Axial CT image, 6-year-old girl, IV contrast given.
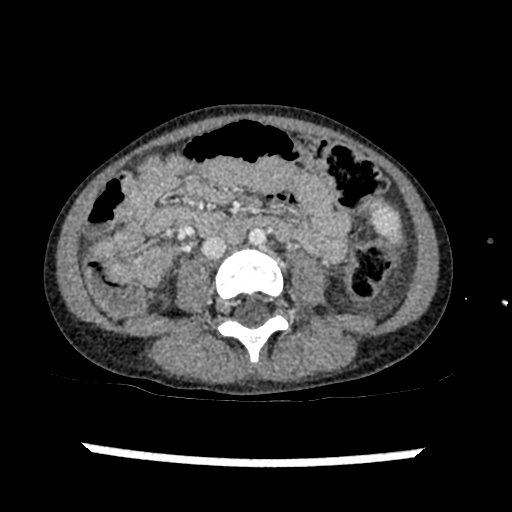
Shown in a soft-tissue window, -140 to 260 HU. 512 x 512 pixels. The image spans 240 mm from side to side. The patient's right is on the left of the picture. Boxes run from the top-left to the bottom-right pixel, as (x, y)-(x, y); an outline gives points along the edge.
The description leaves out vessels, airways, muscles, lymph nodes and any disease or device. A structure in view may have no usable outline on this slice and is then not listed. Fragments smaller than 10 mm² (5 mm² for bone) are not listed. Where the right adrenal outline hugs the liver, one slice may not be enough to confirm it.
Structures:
| Structure | Location |
|---|---|
| Small intestine | outline (240, 118) (259, 120) (286, 130) (318, 166) (333, 204) (351, 216) (348, 252) (341, 263) (331, 264) (316, 259) (293, 239) (280, 242) (274, 228) (266, 224) (250, 227) (246, 239) (239, 244) (229, 243) (217, 233) (200, 236) (190, 224) (166, 227) (163, 237) (174, 241) (178, 250) (168, 271) (152, 289) (139, 281) (115, 275) (99, 255) (83, 252) (86, 242) (82, 232) (84, 217) (97, 192) (113, 174) (124, 168) (134, 168) (147, 153) (171, 153) (190, 136) |
| Large intestine | outline (88, 255) (99, 258) (105, 264) (107, 270) (116, 278) (126, 282) (141, 284) (146, 297) (145, 311) (138, 315) (121, 318) (113, 317) (104, 312) (93, 299) (82, 277) (82, 261); outline (296, 134) (335, 138) (358, 148) (379, 165) (391, 183) (383, 201) (373, 206) (368, 216) (376, 233) (397, 252) (399, 263) (370, 301) (353, 300) (345, 288) (345, 273) (354, 241) (352, 214) (335, 204) (319, 165) (298, 141) |
| Right kidney | (158, 291)-(169, 304) |
| Spleen | (371, 206)-(403, 246) |
| Bones | outline (241, 250) (256, 250) (276, 262) (282, 277) (282, 287) (276, 295) (270, 295) (258, 290) (250, 293) (240, 292) (228, 298) (223, 298) (219, 294) (216, 286) (218, 271) (227, 258); outline (276, 316) (280, 316) (283, 318) (286, 321) (287, 326) (284, 329) (278, 329) (272, 332) (268, 336) (258, 352) (257, 359) (254, 361) (250, 358) (250, 354) (247, 348) (240, 340) (230, 335) (224, 335) (219, 330) (219, 327) (227, 321) (233, 321) (246, 328) (255, 329) |
| Skin surface | outline (221, 105) (282, 105) (322, 114) (386, 152) (422, 186) (447, 232) (452, 281) (439, 321) (413, 352) (377, 373) (356, 380) (304, 391) (244, 396) (176, 389) (118, 375) (90, 361) (65, 337) (46, 297) (44, 259) (51, 230) (67, 200) (97, 168) (146, 132) (182, 114) |